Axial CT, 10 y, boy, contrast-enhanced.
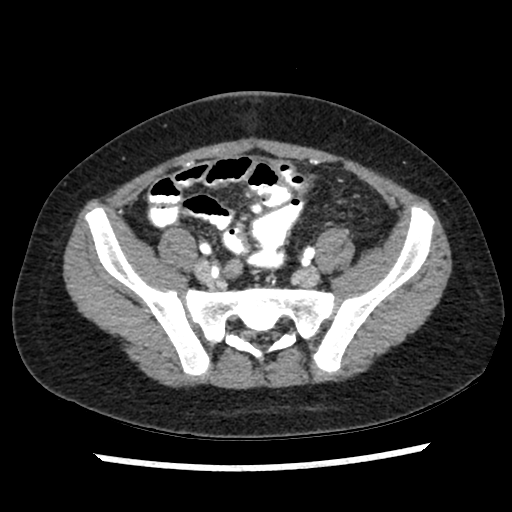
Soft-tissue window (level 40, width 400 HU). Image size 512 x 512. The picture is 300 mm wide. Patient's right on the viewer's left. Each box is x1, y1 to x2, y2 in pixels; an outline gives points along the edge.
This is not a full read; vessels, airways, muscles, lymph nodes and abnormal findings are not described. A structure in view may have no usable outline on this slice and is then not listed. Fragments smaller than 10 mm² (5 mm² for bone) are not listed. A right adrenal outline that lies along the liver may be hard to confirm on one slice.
Anatomy:
Small intestine: outline [232, 155, 288, 159, 300, 173, 315, 174, 307, 198, 295, 193, 247, 221, 245, 231, 252, 248, 243, 256, 243, 273, 235, 280, 228, 279, 222, 272, 224, 263, 232, 256, 222, 245, 213, 226, 196, 217, 182, 216, 177, 224, 157, 229, 149, 223, 145, 205, 148, 187, 156, 178, 198, 162]
Large intestine: outline [295, 196, 303, 198, 305, 205, 288, 240, 285, 266, 281, 269, 262, 269, 246, 264, 244, 259, 255, 250, 248, 234, 250, 221, 263, 212, 286, 203]
Bones: outline [95, 208, 104, 211, 126, 261, 140, 279, 158, 291, 176, 293, 189, 326, 208, 357, 208, 365, 203, 373, 190, 374, 184, 370, 175, 346, 149, 306, 103, 266, 85, 217]; outline [255, 288, 302, 289, 329, 293, 333, 296, 332, 311, 319, 323, 314, 333, 306, 338, 299, 333, 296, 322, 287, 314, 282, 314, 265, 330, 249, 327, 237, 314, 231, 314, 224, 321, 223, 337, 216, 341, 205, 336, 201, 326, 193, 320, 186, 302, 189, 290, 237, 292]; outline [227, 335, 237, 336, 245, 342, 249, 343, 261, 354, 259, 356, 256, 356, 249, 351, 241, 350, 230, 345, 226, 342]; x1=270 y1=334 x2=295 y2=350; outline [413, 207, 421, 208, 434, 222, 424, 261, 409, 278, 383, 298, 368, 314, 345, 347, 339, 367, 335, 371, 320, 368, 314, 355, 331, 327, 337, 311, 345, 300, 359, 297, 373, 289, 393, 268, 407, 237]
Skin surface: outline [244, 90, 301, 94, 355, 110, 422, 150, 463, 192, 483, 232, 503, 300, 501, 324, 489, 358, 480, 374, 464, 390, 409, 417, 370, 429, 294, 439, 218, 441, 157, 433, 106, 419, 56, 397, 31, 374, 14, 336, 12, 305, 34, 224, 50, 193, 80, 162, 133, 126, 193, 100]